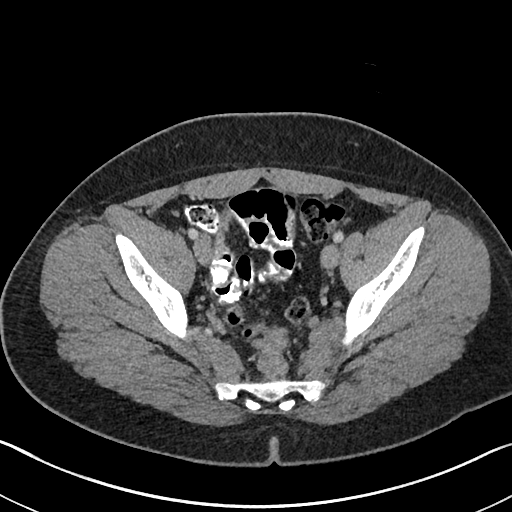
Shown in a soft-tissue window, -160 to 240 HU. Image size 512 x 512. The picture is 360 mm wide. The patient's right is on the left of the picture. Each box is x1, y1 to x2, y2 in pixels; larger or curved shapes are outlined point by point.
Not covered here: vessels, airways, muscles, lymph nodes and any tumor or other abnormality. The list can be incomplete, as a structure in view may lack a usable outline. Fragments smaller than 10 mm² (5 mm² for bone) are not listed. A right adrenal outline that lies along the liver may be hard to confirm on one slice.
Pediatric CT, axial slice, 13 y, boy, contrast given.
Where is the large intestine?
At x1=184 y1=204 x2=218 y2=233; x1=225 y1=304 x2=244 y2=329; x1=242 y1=318 x2=266 y2=349; x1=285 y1=296 x2=311 y2=326; x1=300 y1=197 x2=346 y2=244.
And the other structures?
- Small intestine: outline [266, 186, 279, 188, 297, 198, 297, 233, 292, 244, 297, 257, 293, 273, 285, 282, 257, 284, 248, 298, 225, 307, 212, 293, 207, 279, 214, 256, 212, 237, 219, 228, 222, 210, 233, 195] with a hole [233, 218, 240, 223, 251, 247, 270, 252, 267, 262, 256, 272, 253, 260, 247, 254, 243, 253, 236, 259, 223, 242]
- Rectum: x1=257 y1=324 x2=290 y2=379
- Bones: outline [118, 235, 130, 240, 152, 269, 180, 294, 186, 314, 185, 334, 183, 336, 176, 335, 164, 326, 145, 298, 130, 281, 116, 242]; x1=217 y1=381 x2=322 y2=400; x1=246 y1=400 x2=258 y2=409; x1=280 y1=400 x2=293 y2=409; outline [418, 228, 422, 228, 423, 235, 409, 275, 389, 297, 370, 325, 347, 343, 345, 341, 347, 332, 346, 313, 354, 294, 387, 267, 406, 238]
- Skin surface: outline [234, 112, 311, 112, 353, 120, 393, 138, 431, 161, 473, 197, 511, 248, 510, 396, 471, 411, 421, 439, 370, 455, 313, 465, 222, 467, 190, 463, 106, 439, 56, 415, 23, 388, 1, 352, 0, 294, 18, 259, 45, 220, 86, 177, 137, 142, 186, 120]